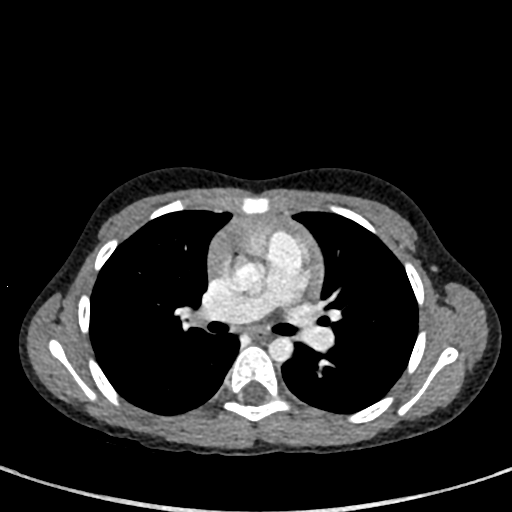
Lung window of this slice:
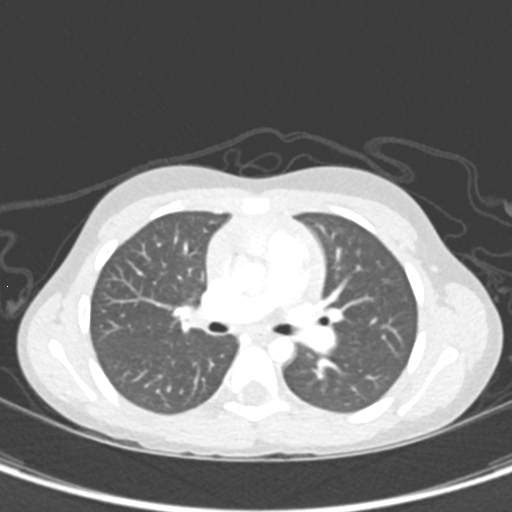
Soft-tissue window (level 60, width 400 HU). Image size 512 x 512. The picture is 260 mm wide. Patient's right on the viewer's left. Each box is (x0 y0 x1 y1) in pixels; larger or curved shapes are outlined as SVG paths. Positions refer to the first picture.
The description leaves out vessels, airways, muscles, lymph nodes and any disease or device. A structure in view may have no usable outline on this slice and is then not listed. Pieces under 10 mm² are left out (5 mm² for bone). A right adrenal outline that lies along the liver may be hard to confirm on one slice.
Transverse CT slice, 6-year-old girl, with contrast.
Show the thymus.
Outline M259 214H273L290 218L302 225L313 238L323 265L321 289L315 299L307 297L312 269V259L308 247L292 232L275 226L261 225L252 228L245 237L244 248L233 251L226 259L222 274L217 278L208 279L209 248L215 235L236 216Z.
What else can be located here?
- Spinal canal: outline M251 381L259 382L269 392L270 398L266 403L251 406L246 404L242 394V389L246 384Z
- Right lung: outline M183 211L226 213L229 218L207 245L206 287L198 304L195 307L180 305L173 310V315L180 321L184 332L191 328L207 332L212 322L224 324L239 345L221 384L207 400L180 413L163 414L132 403L116 390L106 376L90 338V301L100 271L122 243L152 220Z
- Left lung: outline M305 212L340 216L371 233L401 265L417 306V330L405 366L376 401L355 411H331L301 399L287 385L282 373L296 355L298 344L319 355L313 370L319 380L324 377L326 368L337 370L338 367L327 357L336 346L334 324L343 320L344 310L355 303L350 301L342 307L330 306L344 287V280L327 297L322 296L326 256L315 233L296 217Z
- Esophagus: (251 325 270 342)
- Bones: outline M52 340H55L61 346L65 357L73 370L94 393L95 397L93 399L89 398L86 395L69 370L62 362L52 354L49 349V343Z; (78 296 89 332); outline M91 360L98 366L114 390L116 394L117 404L111 402L97 386L89 366Z; (95 240 116 269); (151 201 182 217); outline M276 399L284 402L288 407L287 409L272 412L258 420L248 419L234 411L226 409L224 406L226 403L229 402L241 406L257 407Z; outline M249 347L259 348L269 358L276 380L275 396L272 395L263 384L253 378L244 384L237 392L232 389V374L236 361L240 354Z; (243 198 267 213); outline M332 207L343 208L352 211L366 220L374 230L372 231L364 223L357 219L345 216L334 211Z; outline M386 398H391V402L379 415L373 419L357 423L350 420V418L355 414Z; outline M448 347H452L457 351V357L452 362L444 365L430 380L428 385L417 400L403 414H400L398 412L399 409L421 389L440 355Z; (406 264 423 303); (409 332 425 372)
- Skin surface: outline M170 167L202 168L244 178H268L315 168H345L371 174L400 189L421 210L450 253L477 280L496 312L501 334L500 349L484 386L457 416L433 431L388 447L336 456L268 453L251 457H221L159 453L85 427L61 413L35 389L23 369L19 354L23 320L102 200L136 176Z